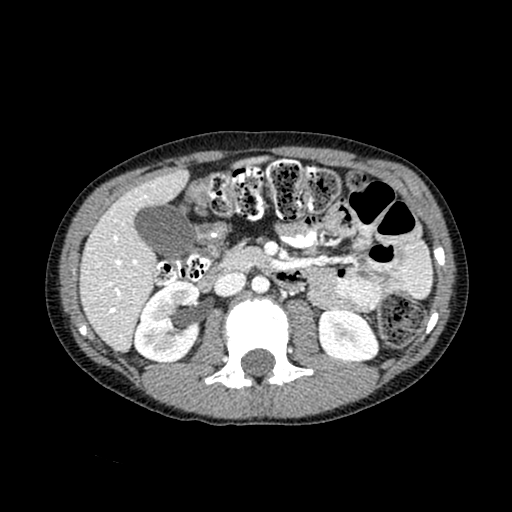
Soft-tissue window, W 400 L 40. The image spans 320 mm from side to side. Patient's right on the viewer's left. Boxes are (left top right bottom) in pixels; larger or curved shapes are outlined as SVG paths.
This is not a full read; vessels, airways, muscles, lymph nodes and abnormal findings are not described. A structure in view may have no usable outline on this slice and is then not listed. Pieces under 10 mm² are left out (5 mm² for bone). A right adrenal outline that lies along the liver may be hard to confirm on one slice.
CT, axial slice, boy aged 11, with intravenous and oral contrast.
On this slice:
- Spinal canal: (244 350 273 375)
- Liver: outline M177 169L188 171L181 189L165 203L140 208L133 219L135 231L154 253L156 263L151 290L135 323L131 345L125 352L118 351L96 332L84 311L80 295L83 251L94 226L113 203L130 190Z; (232 156 268 168)
- Gallbladder: (134 205 191 254)
- Pancreas: (225 248 264 261)
- Duodenum: outline M236 261H255L265 265L271 270L277 271H291L294 269H302L305 271L306 280L301 286L295 289H289L264 273L257 266L253 265L247 271L231 270L220 275L207 291L202 292L198 289V282L216 265Z
- Small intestine: outline M373 181L389 183L420 221L432 265L431 289L422 300L406 291H389L367 313L322 309L308 300L307 268L360 265L364 257L352 248L347 238L337 246L294 248L276 236L274 222L294 223L307 215L322 216L346 193H360Z
- Large intestine: outline M216 222H225L227 224L225 240L219 256L212 262L203 275L197 281L174 279L163 286H156L154 283V273L157 264L167 258L190 254L196 246L195 227L199 224H212Z; outline M281 158L296 160L303 166L316 165L335 170L341 181V193L323 213H305L295 221L279 218L272 208L267 209L258 221H250L237 214L230 218L218 217L209 208L208 213L201 216L195 212L193 204L187 213L180 207L188 186L197 178L245 166H258L263 170Z; (346 170 370 191); (377 293 427 349)
- Right kidney: outline M173 282H188L194 285L198 296L192 304L177 307L172 312L171 330L175 332L195 324L196 338L191 349L181 357L173 361H155L138 351L135 345V333L148 301Z
- Left kidney: (319 310 377 360)
- Bones: outline M248 299L250 301L267 299L282 310L288 325L286 358L297 368L311 369L313 371L311 374L301 375L280 385L271 383L269 379L274 374V355L265 348L256 347L247 351L240 359L243 376L251 381L250 385L237 388L229 387L220 381L208 384L205 382L206 378L220 371L227 363L230 354L226 320L235 306Z; (426 313 437 332); (434 247 444 264)
- Skin surface: outline M223 130H292L356 140L407 160L440 192L453 216L465 251L467 302L459 327L444 352L409 387L371 407L322 423L215 425L174 419L142 407L103 386L66 351L48 316L45 277L54 236L72 203L93 180L137 154L173 140Z